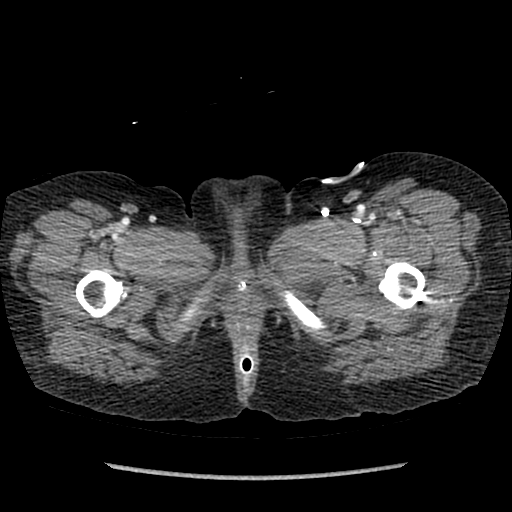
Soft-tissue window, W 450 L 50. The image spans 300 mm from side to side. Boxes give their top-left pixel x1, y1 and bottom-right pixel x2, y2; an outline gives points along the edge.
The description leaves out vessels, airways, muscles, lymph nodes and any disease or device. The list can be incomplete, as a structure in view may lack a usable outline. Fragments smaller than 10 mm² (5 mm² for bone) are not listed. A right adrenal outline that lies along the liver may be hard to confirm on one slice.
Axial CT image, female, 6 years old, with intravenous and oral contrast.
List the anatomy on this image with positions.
Upper right femur: x1=76 y1=270 x2=122 y2=317
Upper left femur: x1=378 y1=262 x2=426 y2=309
Remaining bones: outline [287, 293, 290, 293, 312, 312, 318, 318, 322, 326, 318, 328, 313, 328, 306, 325, 293, 312, 288, 304, 286, 300]
Body surface (skin): outline [404, 151, 435, 154, 467, 166, 495, 188, 510, 214, 510, 298, 491, 355, 479, 378, 464, 391, 449, 399, 398, 414, 366, 413, 334, 420, 285, 421, 259, 411, 246, 411, 218, 421, 193, 423, 139, 421, 99, 413, 50, 395, 32, 379, 18, 350, 1, 298, 1, 213, 17, 191, 59, 174, 82, 170, 115, 172, 142, 184, 168, 188, 184, 195, 213, 178, 256, 175, 267, 176, 283, 185, 302, 182, 313, 187, 341, 182, 372, 158]